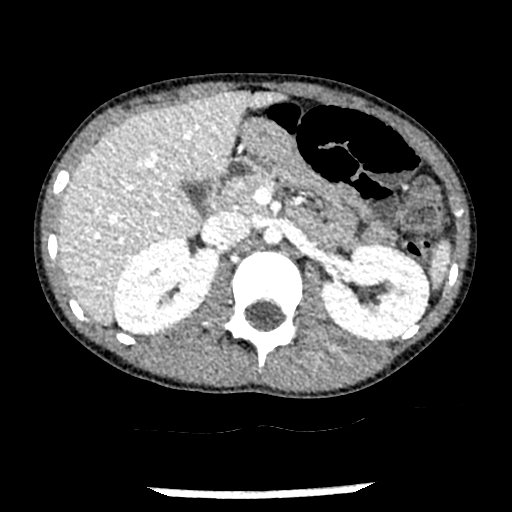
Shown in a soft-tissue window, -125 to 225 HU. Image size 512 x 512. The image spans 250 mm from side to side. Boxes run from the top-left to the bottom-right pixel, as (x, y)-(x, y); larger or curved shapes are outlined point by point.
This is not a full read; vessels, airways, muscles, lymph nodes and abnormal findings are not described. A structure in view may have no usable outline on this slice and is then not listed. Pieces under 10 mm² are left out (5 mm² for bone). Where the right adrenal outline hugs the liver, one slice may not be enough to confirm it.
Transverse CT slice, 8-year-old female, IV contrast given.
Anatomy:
Liver: outline (244, 91) (278, 92) (287, 94) (291, 99) (261, 107) (251, 106) (241, 118) (222, 170) (212, 177) (186, 179) (181, 183) (181, 192) (192, 210) (201, 217) (199, 231) (190, 236) (161, 235) (130, 256) (113, 287) (113, 322) (97, 322) (73, 293) (59, 253) (61, 205) (77, 167) (105, 134) (130, 118) (211, 96)
Right kidney: outline (166, 236) (183, 238) (191, 257) (206, 248) (218, 253) (219, 261) (211, 285) (201, 304) (177, 323) (152, 334) (129, 332) (118, 324) (114, 316) (118, 280) (134, 255)
Gallbladder: outline (203, 179) (206, 180) (209, 185) (208, 201) (205, 211) (203, 213) (198, 213) (185, 195) (182, 186) (188, 181) (196, 181)
Duodenum: outline (245, 155) (252, 155) (264, 161) (266, 163) (266, 173) (253, 173) (228, 179) (223, 185) (223, 207) (217, 211) (209, 212) (208, 207) (212, 182) (224, 171) (228, 161) (231, 158); (298, 213)-(321, 233)
Pancreas: outline (251, 176) (269, 176) (273, 180) (271, 183) (263, 183) (259, 185) (253, 190) (251, 194) (252, 199) (256, 204) (268, 207) (270, 211) (269, 216) (261, 214) (241, 213) (225, 208) (227, 206) (225, 192) (225, 186) (227, 182)
Small intestine: outline (300, 99) (348, 106) (373, 114) (400, 133) (420, 157) (421, 165) (416, 174) (407, 183) (400, 183) (405, 194) (397, 213) (396, 222) (403, 232) (397, 245) (366, 242) (348, 252) (332, 253) (321, 249) (314, 241) (314, 236) (324, 224) (319, 217) (308, 211) (302, 211) (294, 220) (286, 216) (284, 206) (300, 206) (320, 212) (324, 203) (310, 189) (283, 187) (275, 183) (269, 174) (268, 162) (247, 152) (239, 134) (244, 117) (251, 109) with a hole (346, 202) (357, 206) (361, 217) (368, 223) (359, 240) (353, 239) (359, 221) (345, 207)
Spinal canal: outline (258, 300) (269, 300) (275, 303) (281, 311) (281, 322) (279, 325) (269, 331) (263, 332) (255, 329) (248, 323) (244, 315) (245, 310) (251, 304)
Left kidney: outline (363, 245) (387, 246) (404, 253) (421, 267) (427, 279) (428, 300) (423, 314) (406, 330) (389, 339) (367, 339) (348, 332) (331, 318) (322, 300) (326, 281) (347, 285) (357, 302) (369, 307) (378, 306) (381, 303) (378, 295) (395, 288) (386, 277) (361, 272) (354, 266) (351, 256) (356, 248)
Large intestine: outline (419, 174) (429, 176) (438, 183) (449, 219) (449, 225) (439, 236) (426, 268) (403, 249) (402, 243) (405, 233) (398, 220) (403, 200)
Spleen: outline (442, 238) (446, 238) (449, 241) (450, 245) (448, 269) (443, 281) (439, 287) (434, 291) (431, 285) (430, 266) (438, 242)
Bones: (47, 234)-(58, 258); (53, 170)-(68, 193); (70, 299)-(85, 320); (116, 333)-(134, 344); outline (256, 252) (275, 252) (286, 257) (296, 267) (302, 286) (301, 298) (291, 318) (294, 327) (291, 339) (288, 343) (277, 345) (269, 351) (261, 366) (255, 344) (249, 339) (234, 337) (225, 327) (235, 311) (232, 289) (234, 275) (244, 260) with a hole (262, 297) (272, 298) (287, 316) (281, 325) (268, 332) (254, 329) (243, 315) (248, 304); (402, 325)-(418, 338); (449, 264)-(457, 285)
Skin surface: outline (225, 72) (308, 75) (363, 90) (404, 112) (432, 134) (450, 155) (465, 182) (476, 227) (475, 262) (465, 297) (451, 321) (431, 343) (399, 369) (367, 387) (317, 398) (248, 392) (207, 393) (166, 387) (130, 375) (88, 350) (61, 324) (44, 295) (34, 257) (35, 211) (46, 174) (75, 129) (100, 105) (134, 88) (171, 78)